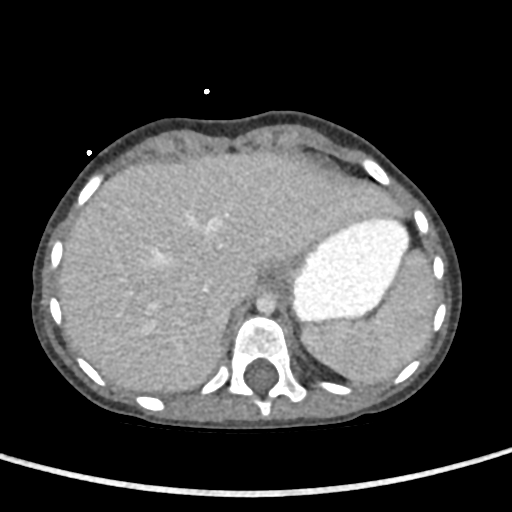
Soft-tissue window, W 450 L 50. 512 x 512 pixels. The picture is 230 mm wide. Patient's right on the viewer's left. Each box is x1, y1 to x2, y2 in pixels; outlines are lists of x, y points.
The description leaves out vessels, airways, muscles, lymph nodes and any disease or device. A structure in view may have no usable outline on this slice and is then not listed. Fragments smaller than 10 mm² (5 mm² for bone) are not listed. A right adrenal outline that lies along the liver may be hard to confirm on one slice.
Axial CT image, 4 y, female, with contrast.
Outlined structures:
The vertebral canal is at x1=244 y1=359 x2=278 y2=392. The esophagus is at x1=265 y1=266 x2=291 y2=290. Liver at outline [258, 152, 308, 158, 379, 186, 396, 196, 405, 206, 406, 213, 372, 211, 349, 217, 295, 255, 267, 269, 233, 311, 227, 324, 221, 361, 199, 385, 176, 393, 150, 394, 114, 383, 89, 364, 74, 347, 59, 299, 61, 262, 81, 211, 108, 180, 132, 164, 172, 156]. Spleen at outline [414, 248, 420, 248, 426, 254, 438, 295, 427, 342, 413, 361, 385, 381, 357, 385, 311, 354, 304, 346, 302, 332, 310, 325, 357, 322, 374, 316, 392, 293, 408, 254]. Stomach: outline [370, 214, 398, 218, 409, 237, 406, 255, 386, 298, 374, 313, 366, 317, 300, 323, 292, 314, 287, 299, 294, 280, 294, 261, 338, 225]. The bone is at x1=50 y1=298 x2=61 y2=323; x1=51 y1=242 x2=62 y2=267; x1=78 y1=177 x2=100 y2=204; outline [79, 358, 85, 361, 96, 371, 104, 383, 103, 385, 97, 383, 83, 370, 78, 361]; x1=137 y1=397 x2=163 y2=410; x1=202 y1=366 x2=228 y2=393; outline [256, 317, 272, 320, 281, 328, 289, 358, 289, 369, 294, 380, 305, 391, 305, 395, 300, 400, 293, 401, 285, 394, 278, 394, 274, 397, 269, 395, 269, 391, 279, 380, 279, 374, 276, 367, 262, 356, 249, 362, 243, 372, 244, 383, 252, 393, 247, 395, 234, 393, 230, 390, 236, 337, 242, 325]; x1=256 y1=401 x2=270 y2=415; x1=322 y1=383 x2=349 y2=394; x1=364 y1=160 x2=388 y2=184; x1=395 y1=361 x2=418 y2=382; x1=414 y1=211 x2=427 y2=232; x1=433 y1=257 x2=443 y2=278; x1=434 y1=305 x2=445 y2=330. Body surface (skin) at outline [270, 111, 310, 114, 357, 134, 405, 174, 431, 203, 449, 234, 461, 277, 459, 318, 440, 365, 417, 391, 388, 409, 315, 427, 243, 432, 174, 429, 122, 415, 94, 403, 78, 391, 49, 359, 32, 318, 36, 252, 58, 203, 100, 151, 140, 126, 166, 118, 227, 119].